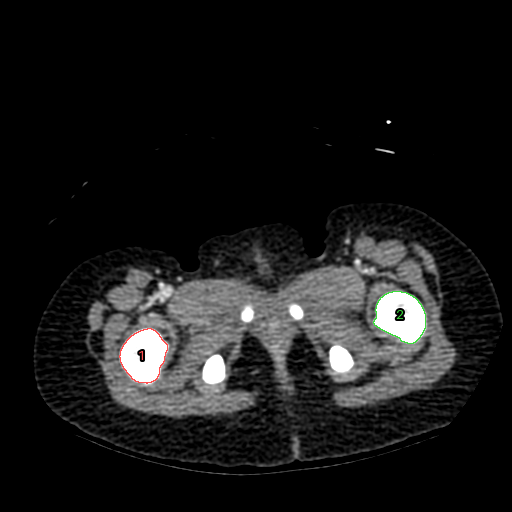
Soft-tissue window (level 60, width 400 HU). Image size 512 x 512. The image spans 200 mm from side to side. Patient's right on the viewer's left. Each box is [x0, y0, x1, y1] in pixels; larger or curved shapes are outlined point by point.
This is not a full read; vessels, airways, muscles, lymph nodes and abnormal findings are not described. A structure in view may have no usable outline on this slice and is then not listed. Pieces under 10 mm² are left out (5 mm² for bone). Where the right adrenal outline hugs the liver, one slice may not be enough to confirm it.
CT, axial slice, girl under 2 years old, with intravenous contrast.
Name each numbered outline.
1: right proximal femur
2: left proximal femur
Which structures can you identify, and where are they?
Rectum: [271, 342, 283, 359]. The right proximal femur is at outline 147,328 151,328 159,334 167,344 167,350 164,361 159,368 157,378 146,383 138,382 131,378 123,368 119,355 123,344 131,335. Left proximal femur: outline 392,291 401,291 412,295 418,300 424,310 425,328 420,337 413,343 401,341 398,337 380,329 373,323 376,317 375,308 378,300 384,294. Other bones at [202, 354, 225, 384]; [241, 306, 253, 321]; [290, 304, 303, 319]; [329, 345, 353, 372]. Skin surface at outline 359,201 397,202 431,215 472,249 495,287 502,312 495,346 468,399 444,427 373,451 276,467 221,467 173,460 154,463 95,443 61,419 41,395 32,363 36,327 59,284 85,259 114,248 138,245 168,252 193,268 197,264 198,247 208,238 272,222 283,222 296,228 307,251 314,255 322,245 328,213 342,204.